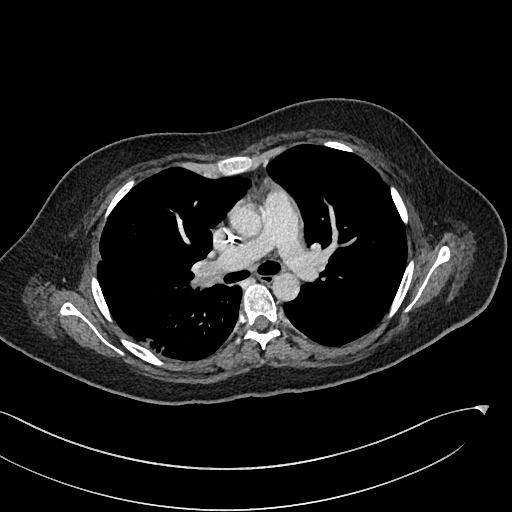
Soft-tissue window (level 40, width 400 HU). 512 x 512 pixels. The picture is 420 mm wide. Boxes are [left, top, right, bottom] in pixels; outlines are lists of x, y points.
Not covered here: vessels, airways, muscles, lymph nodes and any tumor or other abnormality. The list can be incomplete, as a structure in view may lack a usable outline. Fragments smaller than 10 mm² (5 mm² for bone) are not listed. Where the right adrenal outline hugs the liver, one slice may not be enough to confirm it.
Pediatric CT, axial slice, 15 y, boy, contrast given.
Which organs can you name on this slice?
Vertebral canal, right lung, left lung, thymus and esophagus.
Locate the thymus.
Outline 259,168 262,168 267,173 269,178 269,184 260,193 257,193 252,187 252,175 253,172.
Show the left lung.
Outline 301,144 350,152 366,162 389,189 405,231 405,267 387,310 367,332 339,345 326,345 311,339 288,318 284,310 284,305 294,300 303,286 318,279 324,282 329,274 322,273 330,257 358,238 355,235 347,241 338,242 340,231 336,212 322,196 327,206 331,240 325,246 318,241 310,243 306,240 306,223 298,202 270,176 267,169 275,158.
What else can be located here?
Vertebral canal: outline 258,316 264,316 269,321 268,325 261,330 256,328 254,324 255,318
Right lung: outline 173,166 212,179 245,176 251,181 245,195 213,229 211,250 191,267 191,283 200,288 220,282 230,272 248,272 238,283 241,301 237,320 227,339 214,353 191,361 166,357 146,341 137,341 126,334 113,319 97,278 99,241 109,214 138,182
Esophagus: [259, 276, 273, 285]
Bone: outline 66,302 69,302 110,345 118,349 122,353 118,352 100,339 90,325 79,316 72,314 63,315 60,312 60,309; outline 93,279 96,280 101,290 109,314 109,319 101,312 94,299 92,293; outline 129,182 133,182 131,187 106,214 107,209 115,195; outline 122,340 131,342 145,348 161,363 158,365 142,359 129,350 123,344; outline 236,157 249,158 251,160 251,165 243,171 238,171 230,174 225,173 221,166 222,162 230,158; outline 251,285 263,286 270,294 275,306 275,321 271,321 261,313 255,317 253,323 249,323 244,305 244,296 246,290; outline 276,329 279,331 279,335 269,339 266,342 264,348 262,348 260,343 255,339 250,337 244,337 249,330 259,334 266,334; [326, 142, 351, 151]; outline 410,262 413,263 413,271 410,283 401,303 397,309 390,315 394,299 400,287 404,273; outline 392,188 397,192 403,203 407,213 406,221 404,221 401,217 394,202 391,191; outline 443,246 446,246 449,249 449,258 434,268 427,278 427,281 421,293 412,306 406,311 406,308 415,299 419,289 428,276 432,266 437,259 440,249
Body surface (skin): outline 322,98 362,100 394,113 495,209 507,238 507,255 490,301 474,318 394,365 353,381 311,391 179,405 150,403 106,391 62,373 0,340 0,256 25,232 55,186 76,163 125,138 160,132 223,130 291,104